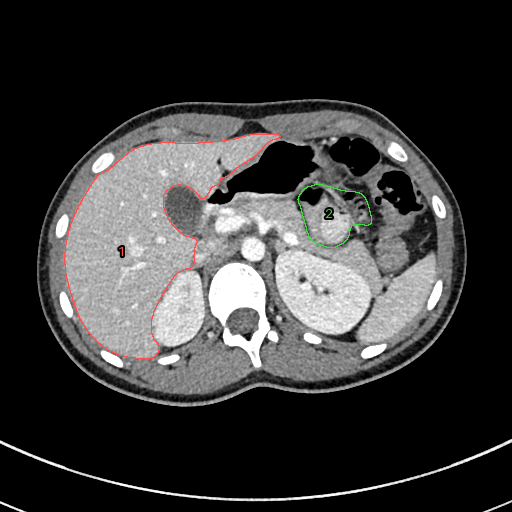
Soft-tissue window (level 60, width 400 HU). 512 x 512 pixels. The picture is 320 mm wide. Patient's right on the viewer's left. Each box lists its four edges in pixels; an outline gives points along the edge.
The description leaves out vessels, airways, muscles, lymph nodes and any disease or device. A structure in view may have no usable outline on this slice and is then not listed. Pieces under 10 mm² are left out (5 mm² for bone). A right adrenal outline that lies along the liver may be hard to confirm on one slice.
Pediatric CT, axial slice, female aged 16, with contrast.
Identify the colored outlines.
1: liver
2: small intestine
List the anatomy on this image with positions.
- Liver: outline (249, 134) (280, 136) (221, 178) (204, 198) (179, 184) (163, 195) (163, 206) (171, 223) (197, 242) (193, 266) (173, 277) (153, 312) (151, 332) (159, 345) (158, 352) (152, 358) (135, 358) (109, 351) (91, 336) (81, 322) (65, 273) (68, 230) (89, 186) (99, 173) (139, 146) (160, 142) (211, 142)
- Right kidney: outline (189, 270) (196, 271) (200, 278) (204, 304) (202, 323) (197, 332) (187, 342) (175, 346) (163, 345) (157, 341) (154, 335) (154, 316) (173, 280) (180, 273)
- Gallbladder: outline (176, 186) (188, 188) (197, 196) (200, 201) (201, 218) (196, 229) (196, 236) (190, 236) (180, 230) (172, 222) (166, 210) (166, 194)
- Right adrenal gland: left=194, top=262, right=206, bottom=268
- Duodenum: outline (217, 186) (232, 191) (235, 194) (235, 198) (233, 202) (228, 205) (214, 207) (211, 210) (205, 226) (198, 233) (198, 227) (202, 220) (201, 204) (208, 196) (211, 190)
- Stomach: outline (281, 138) (298, 142) (313, 141) (335, 168) (335, 181) (328, 183) (310, 180) (293, 198) (237, 199) (233, 190) (220, 185) (222, 179) (256, 157) (270, 142)
- Spinal canal: outline (240, 308) (253, 309) (258, 313) (257, 326) (252, 331) (247, 333) (235, 333) (228, 326) (230, 314)
- Pancreas: outline (274, 198) (286, 198) (296, 205) (305, 233) (316, 245) (331, 249) (351, 240) (362, 242) (371, 254) (380, 273) (381, 290) (379, 294) (373, 297) (367, 280) (351, 266) (302, 249) (295, 232) (287, 231) (251, 213) (238, 211) (231, 207) (239, 199)
- Left adrenal gland: left=274, top=238, right=292, bottom=254
- Left kidney: outline (289, 250) (310, 253) (323, 260) (342, 264) (366, 280) (371, 290) (371, 302) (350, 330) (340, 334) (319, 331) (298, 319) (286, 306) (276, 285) (275, 268) (278, 256)
- Small intestine: outline (314, 184) (361, 193) (367, 201) (371, 223) (352, 225) (347, 239) (335, 247) (326, 247) (312, 241) (306, 231) (297, 199) (304, 188)
- Large intestine: outline (343, 135) (359, 136) (372, 143) (380, 152) (381, 162) (405, 171) (421, 191) (427, 209) (417, 217) (415, 227) (402, 234) (410, 253) (409, 262) (402, 271) (383, 273) (380, 270) (374, 250) (384, 218) (372, 199) (370, 188) (339, 168) (328, 155) (329, 148)
- Spleen: outline (430, 252) (433, 253) (436, 263) (435, 279) (424, 305) (416, 316) (388, 339) (371, 344) (360, 343) (356, 336) (358, 330) (370, 314) (374, 302) (387, 289) (382, 285) (382, 277) (386, 275) (394, 278) (400, 275)
- Skeleton: left=56, top=214, right=68, bottom=237; left=59, top=292, right=72, bottom=317; outline (108, 153) (110, 153) (113, 156) (111, 163) (101, 171) (93, 171) (92, 166) (95, 161) (103, 154); left=101, top=350, right=122, bottom=367; left=158, top=354, right=179, bottom=364; outline (229, 263) (242, 263) (253, 268) (262, 279) (265, 288) (265, 316) (270, 330) (276, 333) (277, 340) (271, 340) (267, 334) (264, 336) (258, 352) (261, 363) (258, 367) (254, 366) (250, 356) (242, 347) (230, 346) (223, 339) (224, 328) (227, 328) (232, 335) (239, 334) (249, 341) (258, 329) (258, 312) (251, 307) (237, 307) (228, 315) (223, 325) (212, 313) (209, 304) (208, 294) (212, 280) (218, 271); left=304, top=332, right=321, bottom=344; left=361, top=344, right=386, bottom=358; left=388, top=142, right=407, bottom=161; outline (439, 280) (442, 284) (441, 293) (434, 306) (431, 309) (428, 309) (427, 301) (436, 282); left=432, top=196, right=445, bottom=217
- Outer skin contour: outline (307, 98) (354, 102) (380, 113) (428, 158) (453, 193) (465, 234) (465, 276) (457, 305) (438, 337) (403, 367) (361, 385) (323, 393) (258, 387) (205, 405) (165, 405) (138, 399) (111, 389) (84, 372) (54, 336) (42, 309) (36, 278) (42, 224) (52, 198) (73, 166) (122, 123) (158, 106) (179, 102) (274, 102)